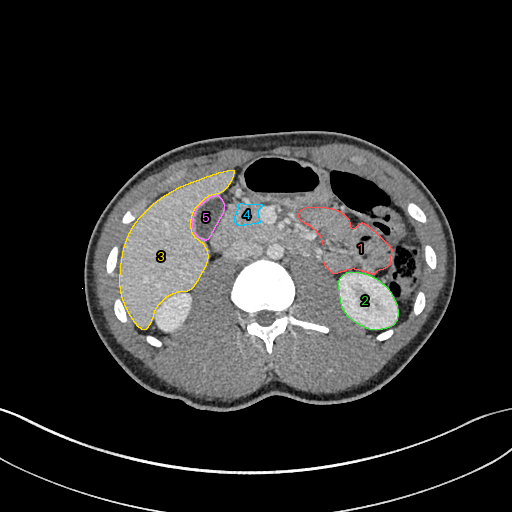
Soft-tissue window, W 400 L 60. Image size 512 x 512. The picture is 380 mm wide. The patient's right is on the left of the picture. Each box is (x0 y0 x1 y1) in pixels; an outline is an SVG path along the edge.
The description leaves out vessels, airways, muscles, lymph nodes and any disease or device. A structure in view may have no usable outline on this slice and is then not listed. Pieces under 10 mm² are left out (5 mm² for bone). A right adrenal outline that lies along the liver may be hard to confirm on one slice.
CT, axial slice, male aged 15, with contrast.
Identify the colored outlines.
1: small intestine
2: left kidney
3: liver
4: pancreas
5: gallbladder
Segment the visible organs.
- Spinal canal: (255 310 275 326)
- Liver: outline M227 170H234L228 186L206 197L194 209L190 220L192 233L207 250L203 271L191 289L167 296L155 309L148 327L141 329L129 315L119 286L122 251L128 233L137 219L164 195Z
- Gallbladder: (192 195 224 240)
- Stomach: outline M264 155L287 156L321 168L327 181L326 200L318 204L296 206L257 199L249 195L240 183L242 169L249 160Z
- Pancreas: (234 203 262 225)
- Duodenum: outline M230 203L236 204L232 218L236 226L243 227L267 224L314 242L317 244V249L312 255H301L280 243L239 239L220 251H214L209 243Z
- Small intestine: outline M305 207H326L338 210L349 219L352 228L361 222L368 225L392 249L390 264L374 274L353 268L332 273L323 262V245L320 236L298 217L299 211Z
- Large intestine: outline M331 169L365 176L382 187L390 195L391 205L401 216L405 226L406 235L400 242L419 247L420 278L414 293L405 303L399 302L387 285L394 249L376 229L353 214L333 196L328 180V172Z
- Right kidney: (154 292 192 333)
- Left kidney: outline M346 272L368 274L389 289L398 309L397 320L393 325L382 329H369L359 325L346 315L340 303L338 289V280Z
- Skeleton: (106 247 117 273); (114 299 126 322); (122 212 134 223); (147 336 161 346); outline M262 259L280 265L291 278L295 292L293 301L283 310L261 309L250 314L234 303L231 298V292L242 270L246 266Z; outline M290 316L296 320L324 326L328 329V331L325 333L313 329H307L300 325L293 324L289 320L286 324L284 331L274 338L272 342V350L270 353L266 349L265 342L260 337L256 335L253 336L249 334L247 331V327L254 322L261 326L267 327L270 326L277 319L283 317L288 318Z; (377 330 392 340); (408 204 425 222); (414 292 425 314); (425 246 436 268)
- Outer skin contour: outline M307 130L346 134L378 146L402 162L431 193L447 220L455 251L453 288L438 324L413 357L387 383L363 397L341 403H307L272 395L239 409L213 411L145 388L110 353L88 310L84 285L86 252L103 211L140 169L180 146L212 138Z